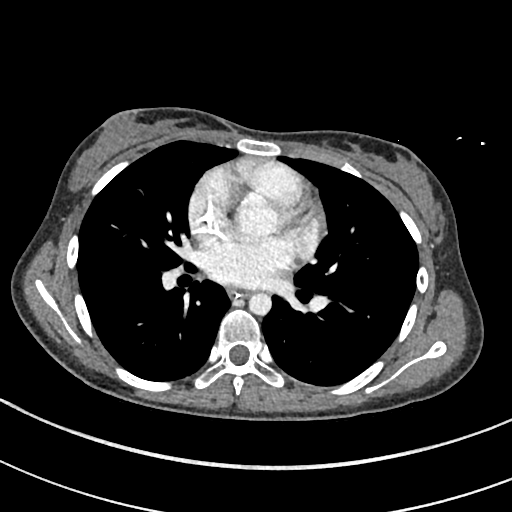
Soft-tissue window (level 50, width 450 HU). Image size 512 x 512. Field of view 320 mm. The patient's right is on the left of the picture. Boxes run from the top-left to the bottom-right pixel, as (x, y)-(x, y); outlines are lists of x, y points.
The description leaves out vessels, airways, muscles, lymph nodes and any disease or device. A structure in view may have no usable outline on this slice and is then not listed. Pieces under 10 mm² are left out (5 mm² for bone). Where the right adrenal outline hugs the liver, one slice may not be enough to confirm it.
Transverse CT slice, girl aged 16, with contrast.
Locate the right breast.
Outline (130, 111) (160, 118) (188, 116) (200, 120) (205, 125) (163, 133) (125, 147) (104, 162) (76, 193) (71, 193) (67, 188) (67, 179) (79, 153) (111, 118).
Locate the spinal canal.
At (230, 345)-(249, 364).
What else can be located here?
Right lung: outline (180, 140) (227, 148) (236, 154) (206, 169) (193, 185) (187, 201) (188, 232) (179, 232) (179, 244) (173, 239) (163, 238) (163, 243) (181, 261) (174, 267) (160, 270) (161, 286) (167, 292) (179, 288) (178, 279) (185, 274) (192, 282) (201, 284) (208, 280) (223, 289) (229, 306) (219, 321) (205, 361) (188, 375) (154, 381) (135, 375) (119, 363) (96, 331) (78, 277) (79, 236) (90, 205) (110, 182) (143, 156) with a hole (167, 210) (172, 214) (170, 224) (165, 219) with a hole (140, 237) (148, 243) (148, 249) (139, 242) with a hole (185, 285) (189, 286) (190, 306) (183, 320) (181, 296); (185, 263)-(194, 271)
Left lung: outline (287, 158) (324, 164) (366, 182) (393, 207) (417, 250) (415, 289) (397, 334) (371, 364) (350, 379) (333, 385) (309, 383) (286, 372) (274, 360) (262, 330) (262, 322) (272, 309) (274, 296) (304, 315) (309, 312) (317, 315) (335, 301) (315, 292) (304, 303) (296, 295) (301, 288) (294, 282) (294, 277) (306, 265) (318, 262) (316, 251) (328, 235) (328, 222) (318, 187) (289, 165) (285, 161) with a hole (336, 261) (337, 269) (325, 276) (327, 269) with a hole (338, 301) (350, 307) (354, 311) (351, 313) (347, 312) (337, 302)
Heart: outline (244, 156) (269, 158) (292, 168) (314, 188) (323, 211) (325, 233) (313, 255) (287, 281) (272, 290) (237, 287) (211, 279) (200, 267) (192, 246) (188, 207) (198, 180) (210, 168)
Esophagus: (227, 289)-(252, 300)
Left breast: outline (327, 138) (380, 144) (410, 155) (428, 175) (443, 203) (449, 222) (449, 233) (444, 241) (439, 245) (435, 241) (419, 211) (398, 183) (325, 146) (321, 142)
Bones: outline (36, 280) (39, 280) (43, 284) (46, 291) (55, 302) (61, 316) (71, 330) (79, 338) (79, 342) (76, 341) (67, 330) (59, 314) (41, 296) (36, 287); (66, 236)-(77, 267); outline (77, 295) (79, 295) (82, 298) (85, 304) (90, 321) (91, 335) (89, 335) (83, 328) (75, 309) (75, 297); outline (122, 162) (126, 162) (127, 164) (100, 190) (94, 194) (92, 193) (92, 190) (98, 180) (107, 171); outline (118, 368) (143, 380) (166, 383) (169, 385) (169, 388) (161, 391) (152, 391) (138, 388) (120, 378) (116, 371); outline (235, 310) (250, 315) (257, 323) (258, 340) (263, 347) (265, 345) (267, 347) (271, 358) (270, 361) (264, 363) (281, 376) (283, 384) (280, 387) (268, 383) (251, 372) (240, 376) (243, 383) (238, 394) (233, 383) (236, 377) (234, 373) (224, 373) (205, 387) (196, 387) (195, 382) (201, 373) (222, 359) (222, 356) (219, 355) (214, 361) (211, 361) (210, 355) (212, 349) (219, 344) (219, 333) (223, 320) with a hole (239, 343) (248, 348) (249, 358) (243, 365) (237, 366) (229, 360) (228, 353) (232, 346); (238, 139)-(279, 155); outline (378, 362) (382, 363) (381, 369) (366, 384) (355, 391) (346, 394) (332, 393) (334, 390) (340, 388); (342, 163)-(360, 176); outline (437, 341) (443, 342) (446, 346) (446, 350) (440, 356) (434, 358) (425, 358) (414, 362) (388, 382) (368, 393) (366, 392) (366, 388) (380, 384) (391, 377) (408, 362) (416, 358) (419, 358) (425, 354); outline (413, 305) (415, 305) (416, 307) (414, 323) (407, 335) (400, 341) (399, 337) (402, 325) (404, 323) (408, 311); outline (402, 212) (408, 215) (415, 224) (420, 233) (420, 242) (417, 242) (408, 230) (401, 217); (416, 267)-(428, 292)
Skin surface: outline (160, 106) (200, 110) (248, 128) (273, 133) (302, 130) (356, 132) (393, 142) (412, 152) (443, 187) (455, 217) (463, 267) (483, 323) (481, 348) (471, 368) (448, 389) (428, 399) (386, 413) (325, 423) (215, 421) (153, 411) (99, 393) (65, 369) (36, 340) (20, 318) (10, 288) (14, 269) (44, 219) (60, 175) (80, 143) (119, 112)